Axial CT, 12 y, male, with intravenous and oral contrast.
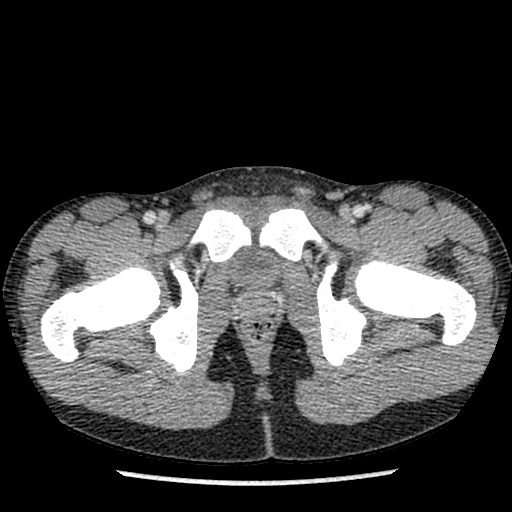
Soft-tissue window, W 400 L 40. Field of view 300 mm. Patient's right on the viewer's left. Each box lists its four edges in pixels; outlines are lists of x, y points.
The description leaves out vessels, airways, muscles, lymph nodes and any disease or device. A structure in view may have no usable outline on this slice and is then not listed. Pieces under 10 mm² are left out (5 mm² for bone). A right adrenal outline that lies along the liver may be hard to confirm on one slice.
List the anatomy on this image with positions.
The bladder is at left=230, top=247, right=279, bottom=289. Rectum at left=239, top=318, right=273, bottom=355. The prostate gland is at left=239, top=293, right=276, bottom=316. The upper right femur is at outline (131, 267) (149, 272) (157, 281) (160, 290) (157, 307) (147, 316) (118, 327) (100, 331) (90, 331) (82, 326) (76, 328) (72, 332) (72, 340) (77, 357) (70, 362) (58, 359) (42, 340) (42, 315) (63, 295) (80, 292). The upper left femur is at outline (378, 261) (438, 280) (456, 282) (465, 289) (476, 303) (475, 320) (467, 336) (454, 345) (445, 345) (442, 342) (445, 320) (440, 313) (424, 318) (408, 317) (384, 313) (365, 305) (356, 294) (356, 277) (363, 266). Remaining bones at outline (173, 265) (186, 274) (197, 294) (198, 303) (196, 356) (192, 365) (183, 371) (178, 371) (161, 357) (156, 350) (155, 338) (150, 332) (152, 324) (170, 307) (177, 307) (180, 304) (182, 290) (174, 274); left=194, top=210, right=251, bottom=261; left=260, top=208, right=319, bottom=260; outline (330, 264) (335, 265) (335, 270) (329, 278) (331, 294) (337, 301) (345, 299) (365, 318) (358, 347) (339, 365) (330, 363) (324, 355) (320, 333) (317, 290) (324, 278) (326, 268). Body surface (skin) at outline (241, 166) (290, 167) (350, 184) (393, 180) (428, 182) (466, 197) (491, 221) (510, 250) (510, 298) (481, 376) (445, 425) (403, 445) (341, 461) (210, 466) (154, 459) (103, 445) (75, 433) (55, 414) (25, 366) (1, 298) (1, 279) (23, 234) (46, 211) (72, 198) (100, 192) (149, 194) (173, 188) (209, 172).